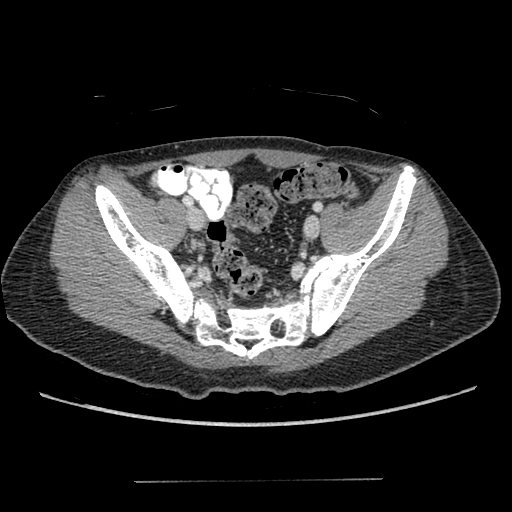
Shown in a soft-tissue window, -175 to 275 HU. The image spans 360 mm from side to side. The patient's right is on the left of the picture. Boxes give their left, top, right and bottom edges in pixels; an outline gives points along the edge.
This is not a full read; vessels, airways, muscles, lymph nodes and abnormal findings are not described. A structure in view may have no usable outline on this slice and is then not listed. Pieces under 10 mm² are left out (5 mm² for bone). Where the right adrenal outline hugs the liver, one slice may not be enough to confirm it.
Transverse CT slice, 15-year-old male, with intravenous and oral contrast.
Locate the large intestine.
Outline (321, 160) (346, 166) (359, 193) (352, 200) (344, 196) (292, 203) (281, 200) (277, 203) (271, 224) (262, 233) (236, 229) (237, 243) (247, 261) (269, 271) (256, 296) (243, 301) (229, 290) (212, 268) (214, 254) (204, 236) (206, 222) (220, 220) (224, 216) (241, 184) (259, 181) (268, 186) (272, 178) (286, 168).
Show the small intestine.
Outline (163, 164) (181, 164) (185, 166) (189, 164) (199, 168) (224, 167) (228, 169) (234, 176) (234, 182) (231, 197) (224, 205) (222, 215) (217, 218) (208, 217) (191, 195) (186, 193) (169, 195) (159, 187) (152, 185) (149, 182) (151, 175).
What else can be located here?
Bones: outline (406, 166) (413, 169) (411, 173) (416, 179) (400, 230) (391, 244) (364, 270) (336, 320) (322, 334) (316, 335) (311, 330) (310, 301) (301, 342) (268, 347) (251, 358) (218, 344) (204, 345) (197, 339) (196, 327) (200, 321) (193, 318) (193, 313) (185, 322) (180, 321) (168, 303) (154, 292) (149, 281) (110, 237) (95, 200) (99, 185) (116, 197) (123, 210) (128, 212) (126, 215) (135, 230) (146, 241) (169, 252) (189, 287) (192, 303) (194, 305) (201, 300) (207, 304) (221, 328) (231, 324) (228, 310) (233, 308) (279, 308) (290, 303) (302, 303) (306, 295) (311, 300) (315, 290) (313, 281) (308, 293) (301, 291) (301, 283) (308, 271) (324, 256) (349, 255) (365, 247) (381, 225) with a hole (277, 318) (285, 322) (285, 331) (280, 338) (270, 330) with a hole (236, 338) (257, 338) (261, 341) (246, 349) (235, 341)
Skin surface: outline (216, 136) (288, 136) (326, 146) (364, 148) (414, 162) (439, 185) (487, 250) (500, 287) (499, 309) (495, 318) (476, 335) (414, 367) (374, 385) (343, 393) (242, 391) (219, 392) (191, 399) (171, 391) (141, 387) (102, 375) (32, 341) (8, 315) (1, 295) (1, 267) (22, 231) (62, 179) (79, 163) (101, 154)